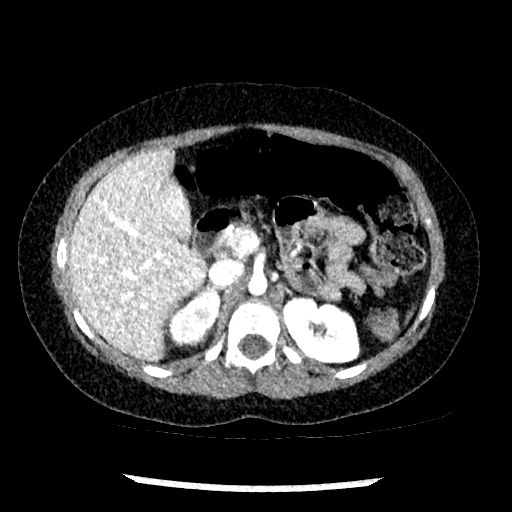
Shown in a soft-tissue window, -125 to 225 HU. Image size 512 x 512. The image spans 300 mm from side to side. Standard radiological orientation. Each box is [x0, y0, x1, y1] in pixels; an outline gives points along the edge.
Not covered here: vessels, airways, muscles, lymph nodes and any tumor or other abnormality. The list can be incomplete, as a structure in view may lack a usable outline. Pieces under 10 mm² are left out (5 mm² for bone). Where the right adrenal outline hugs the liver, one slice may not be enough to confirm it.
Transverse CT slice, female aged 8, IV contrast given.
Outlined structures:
- Liver: outline 151,148 174,150 171,174 189,205 188,243 204,263 206,273 198,289 167,320 164,358 155,363 144,363 109,344 83,317 68,290 66,258 78,215 95,185 124,159
- Spleen: [404, 305, 414, 324]
- Pancreas: outline 238,223 248,225 256,234 254,236 247,236 243,238 241,244 243,256 241,258 237,257 227,247 224,240 224,235 226,231 231,226
- Duodenum: outline 219,205 226,205 240,209 242,218 240,221 231,224 224,231 220,247 204,259 198,255 192,246 192,231 196,221 206,210
- Small intestine: outline 289,197 315,200 331,214 346,214 363,226 366,238 353,249 354,257 349,266 365,283 366,290 362,296 342,288 342,300 338,304 311,297 290,286 275,260 279,244 271,221 277,201
- Large intestine: outline 267,132 279,132 317,144 355,148 386,164 399,178 414,208 416,239 427,254 423,268 412,277 386,287 383,298 379,299 358,268 360,262 369,259 367,245 370,238 366,220 359,211 339,210 322,199 304,195 203,197 184,188 173,173 175,163 191,162 203,148 244,134; [367, 305, 401, 342]
- Right kidney: [168, 287, 220, 346]
- Left kidney: outline 296,297 310,298 318,306 330,304 347,311 355,324 359,343 358,355 342,363 325,363 306,355 292,338 284,321 284,306
- Skeleton: [56, 239, 66, 267]; [74, 310, 93, 337]; [144, 366, 171, 377]; [205, 341, 221, 360]; [226, 303, 279, 372]; [284, 347, 300, 363]; [336, 364, 365, 378]; [420, 288, 434, 319]
- Outer skin contour: outline 207,82 318,86 351,96 415,134 463,193 473,215 479,247 479,278 473,308 447,360 432,377 408,395 379,409 316,425 290,426 260,419 242,419 204,428 174,427 131,417 96,402 63,374 43,346 26,313 18,272 20,229 39,184 77,140 110,116 163,92